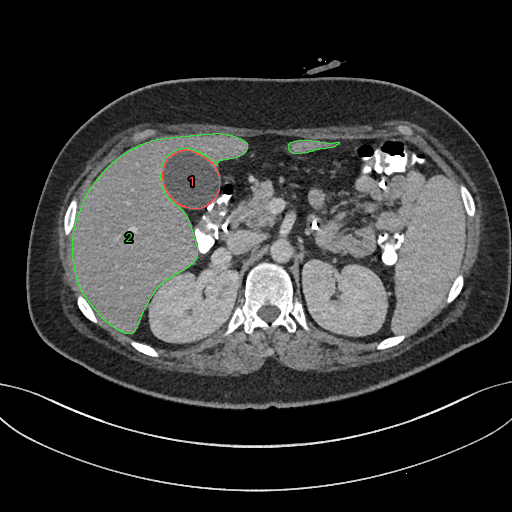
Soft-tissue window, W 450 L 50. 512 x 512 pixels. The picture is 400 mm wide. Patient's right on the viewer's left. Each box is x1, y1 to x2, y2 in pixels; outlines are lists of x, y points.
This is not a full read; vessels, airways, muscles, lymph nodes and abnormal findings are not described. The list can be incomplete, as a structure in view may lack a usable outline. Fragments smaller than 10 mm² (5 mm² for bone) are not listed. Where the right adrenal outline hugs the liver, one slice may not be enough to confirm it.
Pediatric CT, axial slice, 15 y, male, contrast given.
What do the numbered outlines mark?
1: gallbladder
2: liver
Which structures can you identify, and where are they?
- Liver: outline [212, 133, 240, 138, 247, 143, 247, 149, 243, 154, 220, 160, 217, 164, 189, 148, 178, 149, 165, 158, 161, 167, 161, 184, 167, 196, 189, 220, 197, 257, 155, 290, 135, 330, 124, 333, 97, 313, 76, 279, 72, 235, 83, 200, 101, 173, 130, 149, 161, 138]; outline [297, 140, 339, 143, 333, 147, 320, 148, 308, 152, 293, 153, 288, 149, 288, 144, 290, 142]
- Right kidney: outline [227, 270, 237, 272, 235, 300, 228, 317, 214, 332, 196, 341, 183, 343, 164, 341, 155, 335, 150, 327, 149, 306, 155, 293, 164, 283, 186, 272, 194, 274, 194, 289, 204, 298, 204, 290, 210, 281]
- Gallbladder: outline [184, 149, 196, 152, 208, 159, 213, 163, 219, 175, 219, 190, 215, 198, 201, 208, 189, 208, 176, 203, 167, 193, 162, 181, 162, 171, 167, 158, 175, 152]
- Large bowel: outline [226, 180, 230, 180, 234, 185, 232, 196, 229, 199, 228, 210, 218, 229, 218, 238, 207, 252, 202, 253, 198, 248, 194, 234, 194, 227, 207, 211, 207, 207, 217, 197, 220, 191, 221, 183]; outline [386, 138, 399, 138, 409, 150, 413, 152, 423, 152, 426, 155, 425, 163, 416, 163, 403, 174, 394, 173, 388, 175, 385, 173, 380, 174, 375, 171, 371, 174, 361, 173, 361, 162, 355, 154, 356, 147, 362, 144, 376, 144]; outline [397, 231, 403, 233, 403, 242, 395, 251, 397, 254, 396, 261, 393, 264, 388, 265, 381, 258, 383, 251, 377, 243, 376, 235, 380, 232, 392, 233]
- Duodenum: outline [228, 215, 230, 215, 238, 223, 236, 231, 231, 235, 225, 234, 221, 228, 223, 221]
- Pancreas: outline [258, 180, 271, 182, 272, 196, 268, 206, 277, 220, 270, 226, 262, 226, 252, 229, 247, 225, 240, 223, 233, 217, 230, 212, 242, 200, 249, 200, 251, 198, 251, 186]
- Vertebral canal: outline [269, 305, 277, 307, 279, 309, 279, 313, 273, 320, 266, 321, 259, 316, 258, 310, 262, 306]
- Left kidney: outline [312, 259, 326, 263, 332, 271, 335, 289, 331, 300, 341, 295, 342, 270, 350, 264, 369, 269, 379, 279, 386, 292, 387, 309, 384, 321, 376, 332, 363, 336, 343, 335, 330, 331, 315, 321, 308, 309, 302, 282, 302, 268]
- Small bowel: outline [412, 168, 421, 172, 425, 179, 417, 193, 411, 218, 402, 230, 376, 229, 375, 250, 360, 258, 349, 253, 333, 253, 316, 244, 306, 227, 307, 218, 311, 213, 323, 216, 308, 201, 310, 188, 316, 187, 323, 191, 328, 219, 338, 211, 347, 212, 341, 222, 343, 228, 339, 231, 346, 234, 376, 220, 370, 214, 357, 211, 356, 204, 373, 199, 355, 189, 355, 179, 360, 175, 369, 176, 373, 180, 381, 175, 391, 179, 398, 174, 405, 176]
- Spleen: outline [436, 175, 444, 175, 451, 181, 463, 206, 465, 239, 461, 263, 439, 305, 414, 328, 396, 335, 391, 327, 397, 302, 395, 265, 422, 185]
- Bone: outline [72, 202, 75, 202, 75, 217, 71, 229, 68, 233, 66, 233, 64, 226, 64, 218]; outline [80, 297, 83, 298, 91, 308, 96, 319, 95, 321, 88, 318, 80, 309, 78, 305, 78, 298]; outline [132, 342, 149, 346, 155, 351, 157, 355, 148, 355, 139, 351, 132, 345]; outline [261, 264, 272, 264, 281, 268, 287, 274, 292, 289, 291, 303, 294, 305, 297, 302, 301, 305, 307, 328, 297, 320, 291, 311, 287, 315, 295, 324, 294, 331, 289, 331, 282, 324, 273, 325, 281, 310, 266, 295, 256, 311, 256, 315, 266, 323, 266, 326, 256, 326, 251, 332, 247, 332, 242, 322, 227, 333, 234, 312, 238, 308, 241, 309, 246, 302, 245, 290, 248, 276, 253, 269]; outline [397, 336, 403, 336, 403, 339, 395, 345, 384, 348, 378, 348, 379, 344, 384, 340]; outline [459, 276, 461, 276, 463, 281, 461, 289, 452, 300, 448, 301, 450, 290, 455, 280]; outline [462, 187, 469, 193, 473, 201, 474, 211, 472, 215, 470, 215, 466, 211, 464, 200, 462, 197]
- Body surface (skin): outline [317, 70, 328, 70, 348, 78, 390, 82, 413, 90, 447, 111, 479, 145, 493, 170, 510, 215, 510, 301, 496, 328, 479, 343, 374, 391, 317, 405, 265, 409, 218, 409, 160, 399, 104, 379, 53, 349, 40, 336, 30, 316, 26, 266, 30, 233, 42, 190, 56, 158, 73, 134, 114, 100, 151, 84, 187, 78, 298, 78]